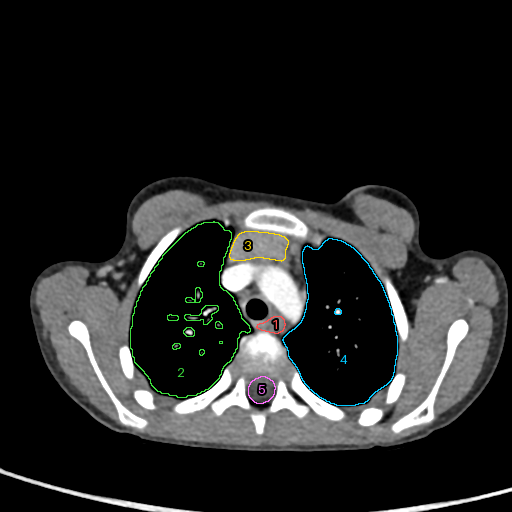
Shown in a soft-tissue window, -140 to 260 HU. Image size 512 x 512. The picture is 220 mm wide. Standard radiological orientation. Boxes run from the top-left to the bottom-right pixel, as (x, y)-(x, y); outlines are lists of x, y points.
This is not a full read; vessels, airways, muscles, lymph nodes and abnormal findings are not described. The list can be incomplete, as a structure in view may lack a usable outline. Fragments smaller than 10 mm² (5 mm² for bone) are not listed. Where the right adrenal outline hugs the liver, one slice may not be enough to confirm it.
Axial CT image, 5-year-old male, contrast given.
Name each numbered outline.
1: esophagus
2: right lung
3: thymus
4: left lung
5: spinal canal
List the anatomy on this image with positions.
Right lung: outline (213, 221) (231, 232) (219, 272) (219, 284) (233, 297) (250, 331) (239, 334) (231, 360) (208, 389) (186, 397) (161, 393) (151, 385) (132, 356) (130, 328) (134, 307) (162, 255) (185, 232) (197, 224) with a hole (206, 305) (218, 307) (206, 324) (202, 319) (187, 320) (184, 317) (186, 314) (199, 315). The thymus is at (229, 231)-(288, 261). Spinal canal: (248, 376)-(275, 403). Esophagus at (256, 316)-(285, 333). Left lung: outline (328, 238) (350, 245) (368, 263) (383, 287) (397, 335) (397, 355) (391, 380) (367, 401) (355, 405) (330, 403) (309, 389) (289, 358) (282, 340) (301, 321) (306, 308) (308, 294) (302, 251) (307, 245) (317, 249). The skeleton is at outline (74, 321) (80, 321) (86, 327) (88, 331) (89, 342) (93, 357) (113, 395) (128, 411) (135, 416) (145, 420) (146, 423) (143, 427) (140, 428) (134, 425) (123, 423) (120, 420) (118, 410) (97, 376) (86, 349) (83, 344) (69, 332) (68, 328) (70, 324); (119, 346)-(133, 378); (134, 390)-(154, 409); outline (175, 229) (178, 230) (177, 234) (161, 253) (143, 281) (140, 283) (138, 281) (139, 276) (147, 259) (160, 241); outline (225, 370) (227, 370) (230, 374) (230, 382) (228, 386) (207, 405) (201, 409) (187, 413) (179, 413) (175, 410) (175, 407) (178, 404) (199, 396) (211, 389) (221, 379); outline (241, 378) (244, 381) (244, 393) (249, 406) (247, 408) (244, 408) (239, 405) (233, 404) (227, 407) (219, 415) (216, 414) (212, 408) (212, 405) (230, 394) (235, 388) (237, 382); (245, 209)-(306, 236); (246, 333)-(281, 360); (252, 415)-(265, 433); outline (281, 381) (285, 385) (288, 394) (295, 403) (300, 406) (304, 406) (307, 409) (306, 413) (303, 416) (299, 417) (286, 407) (276, 411) (270, 410) (272, 402) (277, 393) (278, 384); outline (296, 373) (301, 382) (310, 392) (324, 402) (340, 410) (343, 416) (338, 420) (332, 420) (317, 413) (293, 389) (292, 380) (294, 374); (359, 408)-(382, 426); (386, 281)-(407, 339); (386, 374)-(404, 403); outline (459, 319) (462, 319) (467, 324) (468, 329) (466, 334) (456, 346) (452, 360) (437, 389) (433, 402) (432, 419) (395, 432) (392, 429) (393, 425) (417, 408) (430, 394) (441, 373) (445, 361) (447, 353) (448, 331) (451, 325). Outer skin contour at outline (178, 176) (312, 200) (330, 200) (363, 186) (384, 186) (401, 193) (415, 209) (420, 236) (429, 251) (437, 255) (483, 254) (498, 266) (510, 284) (510, 334) (485, 387) (459, 416) (419, 441) (399, 448) (351, 454) (191, 451) (153, 445) (104, 426) (78, 405) (50, 372) (34, 330) (30, 305) (32, 290) (39, 276) (55, 264) (99, 260) (110, 255) (122, 240) (128, 211) (135, 197) (156, 181).